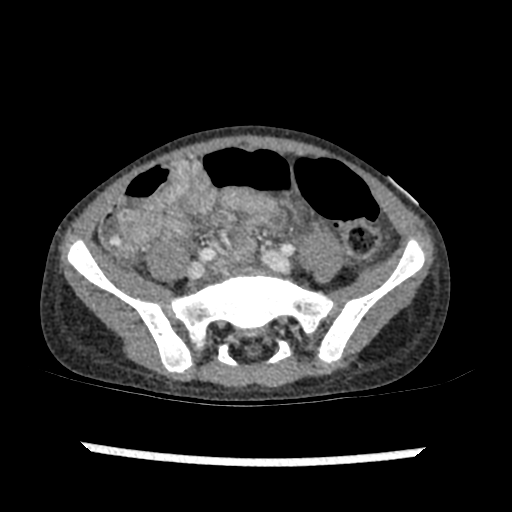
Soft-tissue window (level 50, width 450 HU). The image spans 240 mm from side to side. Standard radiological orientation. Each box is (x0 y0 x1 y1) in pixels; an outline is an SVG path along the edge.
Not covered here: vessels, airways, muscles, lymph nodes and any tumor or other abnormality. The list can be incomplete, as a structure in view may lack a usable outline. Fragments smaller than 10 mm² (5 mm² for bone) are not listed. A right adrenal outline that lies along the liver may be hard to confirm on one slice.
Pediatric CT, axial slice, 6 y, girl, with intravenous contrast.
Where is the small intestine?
Outline M186 157L199 160L206 179L217 191L248 188L262 194L288 195L296 212L293 224L281 232L262 228L257 233L254 260L222 274L212 269V262L234 248L222 229L202 233L198 238V250L193 254L174 239H159L143 251L137 249L118 210L117 201L124 186L134 175L154 164Z.
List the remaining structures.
Large intestine: outline M109 209H114L117 211L121 224L131 244L137 251L144 255L143 259L139 263L134 265L122 263L109 254L101 245L97 234L98 224L103 214Z; outline M229 145L248 149L267 147L298 156H332L345 162L367 181L381 206L379 229L383 237L379 248L368 259L349 256L338 233L294 190L274 194L245 186L217 189L204 172L201 158L211 150Z
Skeleton: outline M77 241H81L85 245L102 273L117 289L136 300L156 304L161 309L171 328L189 352L191 363L186 369L182 371L167 369L152 334L137 310L114 293L90 281L74 267L68 259V253L71 246Z; outline M239 276H268L286 280L324 296L332 306L310 332L293 315H279L257 327H239L217 319L206 326L202 341L197 343L174 313L172 303Z; (218 346 233 364); (271 342 289 361); outline M412 240L418 244L423 253V263L420 268L385 293L366 311L349 336L338 358L329 362L323 360L319 355L322 341L345 305L351 300L365 296L379 288L393 273L408 243Z
Outer skin contour: outline M235 126L277 127L319 138L388 177L433 221L447 255L449 301L435 343L407 374L380 387L348 393L270 401H212L91 379L71 371L54 356L42 329L40 296L48 251L66 215L100 184L161 146L189 134Z